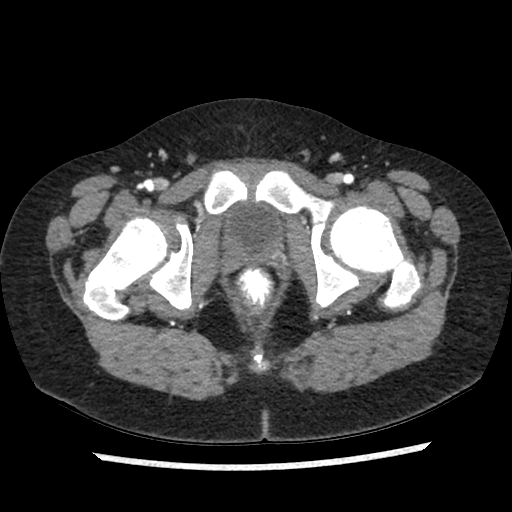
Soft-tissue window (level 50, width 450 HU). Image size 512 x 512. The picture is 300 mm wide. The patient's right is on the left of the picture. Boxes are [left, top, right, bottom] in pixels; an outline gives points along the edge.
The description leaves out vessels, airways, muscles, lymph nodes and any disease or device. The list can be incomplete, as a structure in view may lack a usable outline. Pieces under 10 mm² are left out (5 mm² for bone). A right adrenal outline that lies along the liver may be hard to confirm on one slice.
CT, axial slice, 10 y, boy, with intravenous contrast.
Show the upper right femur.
Outline 138,217 146,217 157,225 166,241 166,253 164,258 148,271 124,288 114,290 114,300 127,306 129,311 123,319 109,320 98,315 83,301 85,283 91,270 101,262 126,223.
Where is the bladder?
Outline 242,201 264,202 275,210 282,227 282,244 277,252 264,257 247,258 233,253 226,247 222,238 225,214 231,206.
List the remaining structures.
- Rectum: [233, 265, 274, 324]
- Upper left femur: outline 356,207 374,208 387,218 399,250 416,268 420,286 405,303 393,306 384,301 394,277 393,268 379,273 353,269 345,265 332,248 330,232 334,223 343,212
- Remaining bones: outline 177,224 185,224 187,226 193,248 189,278 191,303 189,307 183,309 179,309 172,305 150,285 152,275 169,261 172,252 177,253 181,248 181,236 176,228; [204, 171, 247, 213]; outline 271,171 284,172 306,194 332,204 324,222 320,248 338,265 355,275 358,284 340,294 326,306 323,307 316,301 318,282 311,248 312,228 315,224 312,212 303,206 294,213 288,213 265,200 256,200 256,186
- Body surface (skin): outline 230,98 262,98 321,112 374,138 434,156 462,172 482,191 510,238 510,298 489,358 470,388 431,411 378,431 313,443 252,445 186,445 131,435 93,421 39,389 19,351 1,298 1,236 17,206 41,178 60,165 114,146 185,108